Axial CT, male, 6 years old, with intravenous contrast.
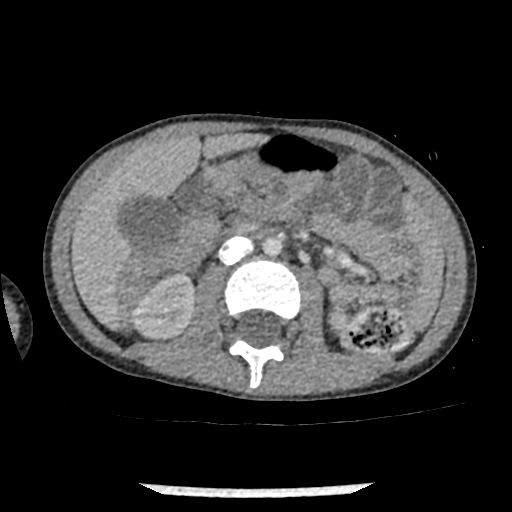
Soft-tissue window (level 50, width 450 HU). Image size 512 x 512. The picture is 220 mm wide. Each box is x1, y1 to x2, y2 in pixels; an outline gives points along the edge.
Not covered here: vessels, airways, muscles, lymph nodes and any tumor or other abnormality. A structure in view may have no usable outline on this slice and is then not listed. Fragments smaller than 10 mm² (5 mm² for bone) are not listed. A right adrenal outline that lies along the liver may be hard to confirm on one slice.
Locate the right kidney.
Outline [174, 275, 187, 277, 193, 287, 194, 301, 189, 322, 180, 333, 173, 337, 152, 338, 145, 336, 139, 332, 134, 324, 135, 310, 141, 299, 150, 290].
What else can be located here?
Liver: outline [221, 133, 269, 136, 257, 145, 213, 157, 200, 153, 193, 171, 167, 195, 156, 191, 133, 191, 117, 202, 113, 226, 129, 252, 117, 270, 118, 323, 116, 329, 110, 329, 83, 301, 72, 270, 72, 237, 83, 205, 107, 173, 133, 151, 171, 138, 194, 135, 201, 142]
Gallbladder: outline [133, 193, 159, 195, 167, 199, 176, 209, 180, 221, 179, 231, 175, 243, 168, 251, 158, 255, 139, 253, 132, 249, 119, 234, 115, 224, 118, 205, 123, 198]
Duodenum: x1=248 y1=227 x2=282 y2=238
Small intestine: outline [208, 166, 211, 166, 213, 169, 211, 175, 203, 186, 203, 207, 201, 209, 194, 211, 185, 211, 174, 200, 175, 193, 194, 174, 202, 168]; outline [365, 164, 372, 168, 391, 169, 398, 176, 401, 187, 428, 213, 441, 240, 441, 291, 435, 311, 421, 331, 416, 330, 400, 308, 389, 303, 364, 298, 347, 302, 330, 300, 328, 287, 317, 275, 322, 266, 331, 267, 351, 284, 375, 285, 381, 280, 375, 266, 360, 260, 343, 244, 288, 223, 256, 221, 231, 226, 225, 220, 227, 213, 222, 209, 223, 201, 256, 186, 267, 184, 282, 194, 286, 191, 284, 179, 287, 176, 312, 174, 328, 179, 341, 165]
Large intestine: outline [280, 131, 293, 132, 335, 151, 341, 156, 341, 162, 326, 174, 283, 174, 278, 170, 269, 179, 261, 183, 248, 181, 245, 190, 223, 198, 218, 207, 220, 232, 212, 251, 193, 272, 171, 273, 154, 283, 133, 310, 131, 332, 122, 333, 119, 330, 118, 275, 126, 259, 131, 254, 146, 257, 167, 254, 178, 241, 182, 217, 205, 208, 205, 187, 217, 166, 245, 154, 253, 156, 259, 146]; outline [369, 305, 389, 306, 400, 310, 406, 316, 414, 331, 413, 341, 403, 349, 385, 353, 358, 352, 343, 348, 339, 344, 342, 332, 354, 314]; x1=344 y1=154 x2=367 y2=164
Left kidney: x1=327 y1=303 x2=349 y2=333
Skeleton: outline [258, 260, 279, 263, 294, 276, 300, 295, 300, 305, 292, 317, 286, 318, 269, 309, 258, 307, 235, 314, 229, 312, 225, 290, 230, 278, 244, 264]; outline [238, 340, 241, 340, 256, 349, 262, 349, 269, 346, 277, 346, 283, 354, 283, 358, 281, 360, 275, 360, 273, 358, 270, 358, 263, 363, 261, 367, 261, 378, 258, 385, 255, 387, 250, 387, 250, 364, 241, 355, 232, 354, 229, 350]
Outer skin contour: outline [7, 290, 17, 293, 24, 300, 29, 310, 31, 322, 27, 333, 24, 335, 20, 335, 15, 331, 6, 309, 1, 303, 1, 300, 3, 300, 7, 304, 16, 326, 21, 331, 23, 331, 26, 327, 26, 311, 21, 302, 15, 296, 9, 293, 1, 296, 1, 293]; outline [211, 112, 308, 121, 337, 120, 353, 124, 394, 144, 439, 181, 467, 225, 477, 274, 465, 326, 451, 350, 434, 367, 412, 381, 365, 395, 317, 401, 256, 401, 124, 373, 83, 351, 64, 332, 46, 299, 42, 255, 50, 215, 70, 177, 97, 150, 123, 134, 158, 120]